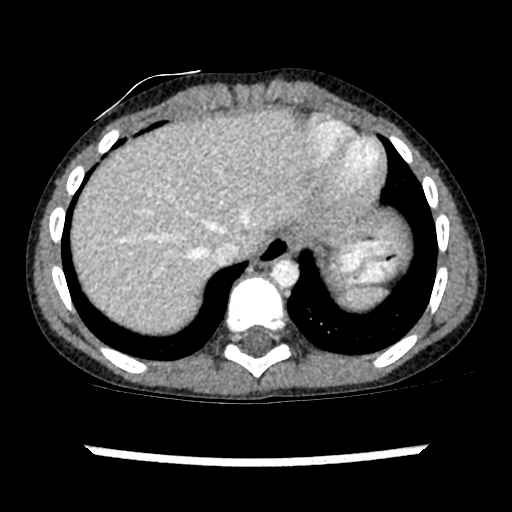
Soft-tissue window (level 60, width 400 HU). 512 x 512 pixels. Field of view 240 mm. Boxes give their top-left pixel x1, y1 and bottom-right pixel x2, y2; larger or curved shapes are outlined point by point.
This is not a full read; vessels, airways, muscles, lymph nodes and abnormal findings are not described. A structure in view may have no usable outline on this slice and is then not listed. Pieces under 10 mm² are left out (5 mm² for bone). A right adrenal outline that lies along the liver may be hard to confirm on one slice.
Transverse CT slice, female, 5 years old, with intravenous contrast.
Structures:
- Vertebral canal: x1=242 y1=326 x2=271 y2=357
- Right lung: outline [65, 237, 73, 276, 86, 302, 106, 320, 108, 326, 114, 326, 145, 340, 171, 339, 188, 329, 204, 309, 210, 281, 223, 270, 238, 267, 238, 271, 229, 284, 225, 308, 219, 322, 199, 347, 172, 359, 144, 357, 107, 343, 82, 318, 72, 298, 64, 270, 62, 248]; area 9.7 cm²
- Left lung: outline [386, 142, 417, 181, 433, 223, 435, 267, 431, 290, 419, 316, 394, 341, 367, 349, 364, 340, 355, 335, 355, 342, 349, 343, 349, 350, 338, 344, 322, 346, 299, 327, 288, 309, 288, 301, 302, 277, 302, 259, 310, 261, 330, 307, 342, 316, 356, 320, 372, 318, 400, 289, 416, 261, 416, 224, 386, 195, 390, 189]; area 18.7 cm²
- Heart: outline [310, 112, 333, 114, 378, 139, 385, 153, 387, 169, 383, 188, 373, 206, 362, 210, 342, 209, 319, 191, 298, 147, 302, 118]; area 14.4 cm²
- Esophagus: x1=254 y1=229 x2=303 y2=268; area 2.9 cm²
- Liver: outline [278, 107, 299, 114, 297, 153, 320, 196, 343, 212, 368, 213, 347, 233, 328, 240, 314, 239, 289, 227, 267, 233, 248, 256, 217, 268, 207, 277, 195, 314, 174, 333, 143, 334, 122, 327, 106, 316, 85, 294, 70, 244, 74, 207, 96, 167, 126, 142, 169, 123]; area 84.8 cm²
- Spleen: x1=335 y1=286 x2=388 y2=312; area 2.2 cm²
- Stomach: outline [384, 203, 398, 207, 411, 230, 413, 250, 405, 273, 392, 283, 358, 285, 334, 292, 324, 275, 317, 245, 345, 237]; area 12.4 cm²
- Bone: x1=49 y1=207 x2=64 y2=241; x1=51 y1=266 x2=71 y2=309; x1=66 y1=166 x2=83 y2=194; x1=98 y1=130 x2=118 y2=152; outline [102, 348, 107, 348, 130, 357, 142, 363, 145, 366, 145, 369, 139, 373, 133, 373, 122, 369, 112, 363, 102, 353]; outline [282, 344, 287, 346, 288, 351, 290, 353, 289, 356, 268, 366, 257, 377, 241, 364, 227, 358, 224, 354, 227, 346, 233, 345, 237, 347, 242, 353, 248, 356, 253, 358, 260, 358]; x1=228 y1=277 x2=283 y2=331; outline [412, 335, 416, 337, 416, 340, 413, 345, 403, 355, 386, 366, 377, 367, 374, 364, 374, 362, 392, 346]; x1=390 y1=136 x2=412 y2=162; x1=423 y1=176 x2=438 y2=207; outline [440, 268, 445, 268, 447, 272, 447, 281, 440, 302, 437, 308, 432, 312, 430, 299, 436, 276]; x1=436 y1=215 x2=449 y2=250
- Body surface (skin): outline [277, 68, 315, 70, 367, 92, 412, 126, 445, 163, 475, 217, 485, 254, 484, 296, 469, 331, 442, 358, 405, 380, 358, 393, 308, 399, 274, 398, 235, 403, 157, 397, 107, 383, 75, 366, 53, 347, 40, 329, 26, 282, 26, 249, 32, 219, 61, 160, 107, 109, 171, 77, 194, 71, 253, 72]